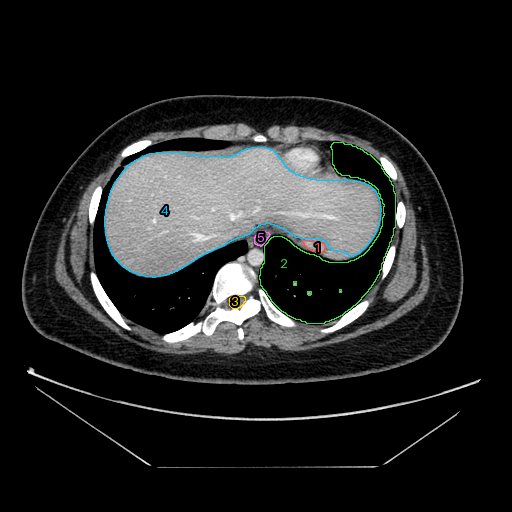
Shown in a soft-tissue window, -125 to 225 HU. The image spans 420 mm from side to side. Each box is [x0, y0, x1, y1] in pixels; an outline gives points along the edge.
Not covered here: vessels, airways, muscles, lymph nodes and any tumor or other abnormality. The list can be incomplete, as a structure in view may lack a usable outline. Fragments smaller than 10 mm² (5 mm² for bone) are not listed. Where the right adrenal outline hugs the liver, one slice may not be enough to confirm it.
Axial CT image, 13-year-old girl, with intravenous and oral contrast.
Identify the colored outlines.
1: stomach
2: left lung
3: spinal canal
4: liver
5: esophagus
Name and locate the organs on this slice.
| Structure | Location |
|---|---|
| Right lung | outline 103,199 102,227 107,251 118,266 138,278 171,276 236,242 243,241 247,249 217,269 203,306 188,323 166,333 155,331 127,317 109,297 96,272 94,225; outline 179,138 202,138 205,140 221,140 225,143 225,146 215,149 161,149 159,151 150,150 150,147 156,144 166,142 169,140 176,140; about 49.9 cm² on this slice |
| Liver | outline 251,147 273,150 290,170 307,178 347,179 370,185 379,197 381,211 379,225 369,243 359,253 350,256 331,249 323,240 295,237 276,225 266,223 166,275 140,275 129,271 114,258 105,235 105,209 114,182 131,162 156,152 229,157; about 159.0 cm² on this slice |
| Spinal canal | outline 232,295 245,297 245,301 240,307 232,308 229,305 229,298 |
| Esophagus | outline 259,231 265,231 270,234 261,246 254,243 254,237; about 1.2 cm² on this slice |
| Left lung | outline 333,142 356,146 381,165 395,193 395,227 379,274 361,299 334,319 324,323 306,323 281,311 260,285 264,245 271,237 282,236 323,260 347,262 369,248 380,231 384,214 384,205 373,185 336,171 330,147; about 64.9 cm² on this slice |
| Heart | outline 298,146 308,146 316,152 319,158 319,165 314,171 310,173 299,171 288,164 285,160 284,155 286,152 290,148; about 5.1 cm² on this slice |
| Stomach | outline 302,240 322,242 325,245 325,248 321,253 317,253 307,248 302,242; about 1.5 cm² on this slice |
| Skeleton | outline 98,187 101,189 99,202 97,205 95,216 93,220 90,221 89,205 93,193; outline 92,274 96,277 103,291 117,310 123,322 129,328 128,329 120,325 105,310 101,304 92,285; outline 144,140 148,140 150,143 144,148 134,153 122,155 123,151 126,148 132,144; outline 260,290 273,306 291,321 292,324 290,326 283,326 271,319 261,302 259,304 259,310 252,316 246,318 240,324 224,320 219,322 209,335 200,328 199,331 184,340 169,342 164,338 167,334 175,332 189,324 195,326 200,323 203,325 208,316 218,308 226,311 230,311 232,309 239,310 249,299 257,300 260,303 262,301; outline 231,263 239,264 241,268 241,273 248,281 250,288 243,294 235,293 229,295 222,301 217,302 213,295 216,276 224,266; [237, 328, 243, 339]; [255, 136, 265, 141]; outline 362,302 366,302 367,306 363,312 355,319 333,331 322,331 334,326 345,314; outline 381,158 385,158 393,166 396,172 395,178 391,177 384,169 381,162; outline 391,247 395,249 395,252 389,270 384,276 383,265; outline 400,202 403,204 405,209 405,219 401,226 398,225 396,219 398,204 |
| Outer skin contour | outline 202,94 312,96 344,102 386,122 419,151 435,174 447,201 463,266 459,310 449,333 435,350 409,365 353,379 266,387 205,385 143,375 102,363 50,341 32,326 22,302 24,262 38,219 66,171 97,136 127,114 161,100 |